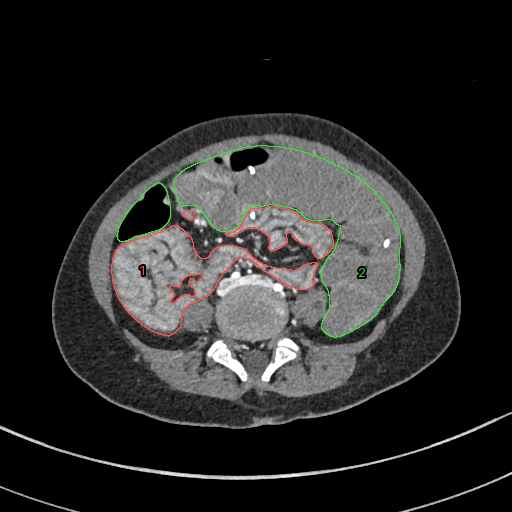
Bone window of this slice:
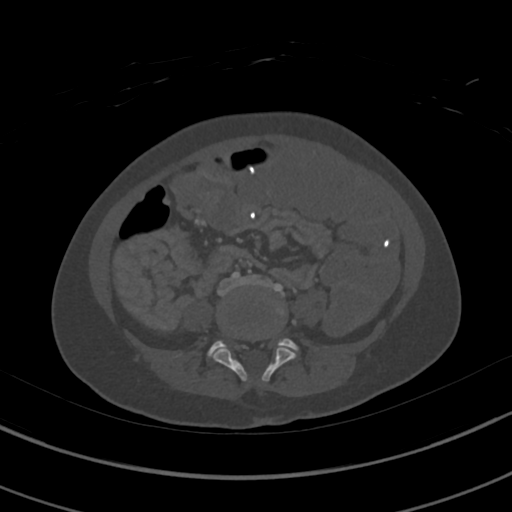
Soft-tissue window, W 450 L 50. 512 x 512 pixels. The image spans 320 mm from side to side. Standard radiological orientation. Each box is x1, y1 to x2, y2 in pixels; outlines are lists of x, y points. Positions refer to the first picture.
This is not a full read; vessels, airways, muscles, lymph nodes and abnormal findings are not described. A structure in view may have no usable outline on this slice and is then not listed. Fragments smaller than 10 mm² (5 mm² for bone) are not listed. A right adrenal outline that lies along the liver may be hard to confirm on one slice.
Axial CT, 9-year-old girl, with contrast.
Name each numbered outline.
1: small intestine
2: large intestine
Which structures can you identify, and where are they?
Small intestine: outline [172, 225, 179, 226, 191, 237, 201, 258, 207, 257, 218, 246, 233, 245, 243, 248, 263, 264, 276, 268, 295, 270, 316, 262, 315, 282, 307, 289, 297, 289, 279, 281, 251, 260, 240, 258, 222, 274, 209, 295, 185, 309, 181, 325, 174, 333, 168, 336, 154, 332, 138, 322, 119, 300, 112, 282, 112, 258, 121, 245] with a hole [191, 274, 202, 276, 197, 281, 193, 278, 188, 281, 195, 294, 184, 294, 172, 303, 170, 300, 174, 294, 169, 287, 179, 287, 181, 281]; x1=183 y1=210 x2=195 y2=220; outline [267, 206, 292, 210, 304, 220, 325, 225, 330, 230, 333, 239, 333, 246, 330, 251, 323, 257, 317, 258, 310, 245, 299, 242, 290, 232, 286, 234, 287, 242, 274, 250, 268, 248, 270, 242, 268, 236, 254, 227, 243, 229, 234, 236, 226, 235, 241, 225, 246, 212, 250, 208, 264, 208]. Large intestine at outline [157, 182, 161, 183, 167, 191, 170, 205, 170, 218, 168, 222, 158, 230, 125, 241, 119, 241, 116, 235, 125, 214, 140, 196, 150, 186]; outline [256, 145, 301, 150, 347, 170, 377, 193, 395, 219, 400, 234, 397, 285, 377, 313, 352, 331, 333, 337, 321, 328, 329, 308, 328, 291, 321, 280, 321, 270, 335, 247, 339, 225, 330, 219, 310, 220, 295, 209, 269, 204, 249, 207, 237, 227, 220, 231, 211, 225, 197, 206, 179, 204, 173, 181, 182, 170, 224, 152]. Bones: outline [218, 340, 220, 340, 225, 345, 230, 352, 231, 357, 242, 366, 246, 373, 245, 380, 243, 380, 233, 370, 224, 364, 216, 361, 211, 356, 208, 355, 209, 349]; outline [284, 338, 291, 340, 296, 345, 297, 349, 292, 350, 295, 353, 295, 357, 277, 367, 269, 376, 268, 380, 265, 381, 262, 379, 263, 373, 266, 368, 275, 361, 275, 354, 276, 349, 278, 347, 278, 342]. The skin surface is at outline [262, 112, 309, 114, 339, 124, 377, 150, 410, 182, 435, 216, 453, 260, 461, 303, 455, 334, 431, 364, 407, 381, 350, 409, 324, 417, 269, 427, 232, 429, 175, 425, 123, 409, 84, 382, 69, 367, 56, 343, 52, 299, 68, 246, 97, 199, 149, 149, 176, 132, 205, 120].